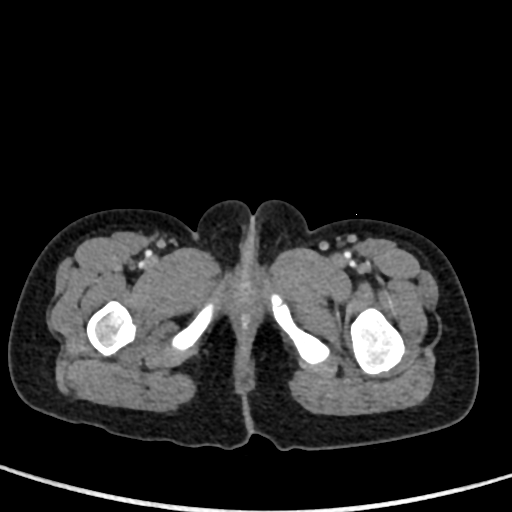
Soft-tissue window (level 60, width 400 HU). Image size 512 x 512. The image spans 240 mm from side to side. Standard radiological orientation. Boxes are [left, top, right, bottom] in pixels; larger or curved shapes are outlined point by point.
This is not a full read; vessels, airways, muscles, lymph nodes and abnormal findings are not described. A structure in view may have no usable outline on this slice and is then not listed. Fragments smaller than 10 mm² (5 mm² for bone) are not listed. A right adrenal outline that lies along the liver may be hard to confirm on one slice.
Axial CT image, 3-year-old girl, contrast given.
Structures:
The upper right femur is at [86, 300, 136, 357]. Upper left femur at outline 368,307 373,307 384,315 399,333 405,345 405,353 401,362 389,371 378,375 368,374 360,367 353,352 350,334 351,324. Remaining bones at outline 207,306 211,307 211,316 207,325 197,339 191,345 184,349 179,349 175,347 173,344 174,338 185,329; outline 274,296 277,296 287,307 292,321 300,330 316,338 327,348 328,354 323,360 317,363 310,363 301,356 293,340 280,325 274,315 272,308 272,298. Body surface (skin) at outline 230,200 241,202 252,211 263,202 284,202 298,210 313,230 331,222 365,218 402,226 430,240 453,267 475,328 479,381 469,410 456,423 426,435 370,449 310,453 282,449 259,440 233,449 131,441 86,425 47,417 31,409 20,398 10,377 6,355 12,319 32,266 44,247 63,228 96,212 143,208 178,218 193,229 207,210.